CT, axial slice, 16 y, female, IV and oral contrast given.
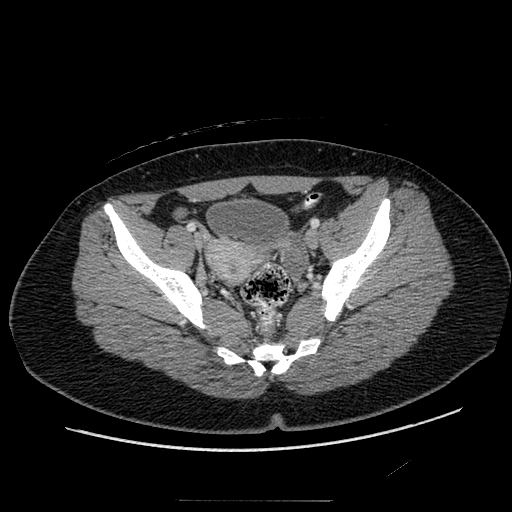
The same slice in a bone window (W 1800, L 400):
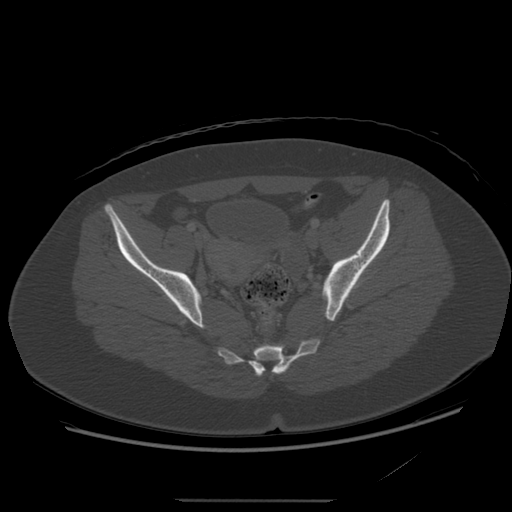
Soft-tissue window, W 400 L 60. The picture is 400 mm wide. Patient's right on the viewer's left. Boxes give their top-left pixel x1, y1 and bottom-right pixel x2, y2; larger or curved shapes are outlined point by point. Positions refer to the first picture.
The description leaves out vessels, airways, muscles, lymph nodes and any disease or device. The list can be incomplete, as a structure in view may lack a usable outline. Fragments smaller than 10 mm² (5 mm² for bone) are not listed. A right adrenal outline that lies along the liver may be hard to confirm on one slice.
Structures:
The gonads are at x1=174 y1=208 x2=186 y2=219; x1=281 y1=236 x2=308 y2=281. Uterus with cervix: x1=204 y1=238 x2=265 y2=283. The bladder is at outline [236, 199, 256, 199, 277, 206, 287, 216, 287, 231, 278, 237, 257, 242, 216, 233, 208, 224, 206, 211, 216, 203]. Large bowel at x1=240 y1=261 x2=291 y2=307; outline [312, 192, 319, 192, 321, 194, 320, 198, 315, 205, 310, 209, 296, 212, 293, 208]. The rectum is at x1=258 y1=308 x2=276 y2=335. Bone: outline [106, 204, 111, 205, 140, 249, 150, 260, 161, 267, 182, 271, 188, 276, 201, 296, 199, 304, 202, 313, 201, 327, 182, 313, 149, 278, 138, 271, 122, 255, 117, 245, 110, 217, 104, 209]; outline [219, 348, 224, 348, 233, 352, 243, 361, 231, 364, 226, 363, 224, 358, 218, 354]; outline [312, 339, 319, 340, 315, 352, 300, 356, 297, 359, 295, 359, 290, 363, 287, 369, 281, 373, 277, 374, 271, 370, 279, 361, 277, 359, 271, 359, 268, 357, 265, 359, 257, 359, 256, 360, 265, 369, 259, 376, 248, 363, 249, 360, 254, 360, 256, 358, 253, 354, 253, 351, 261, 345, 281, 345, 283, 346, 281, 353, 284, 356, 290, 356, 297, 351, 300, 343, 303, 340, 307, 341]; outline [384, 199, 389, 200, 390, 221, 390, 230, 386, 242, 378, 256, 360, 276, 359, 278, 362, 281, 345, 298, 335, 319, 333, 321, 329, 320, 325, 315, 327, 300, 322, 294, 323, 283, 332, 264, 354, 253, 362, 244]. The body surface (skin) is at outline [280, 138, 331, 142, 401, 158, 434, 176, 476, 211, 493, 233, 511, 268, 510, 291, 499, 332, 485, 358, 436, 393, 373, 419, 305, 433, 276, 430, 243, 436, 193, 435, 114, 419, 72, 402, 29, 372, 10, 325, 12, 295, 29, 258, 77, 196, 118, 172, 171, 152, 210, 144].